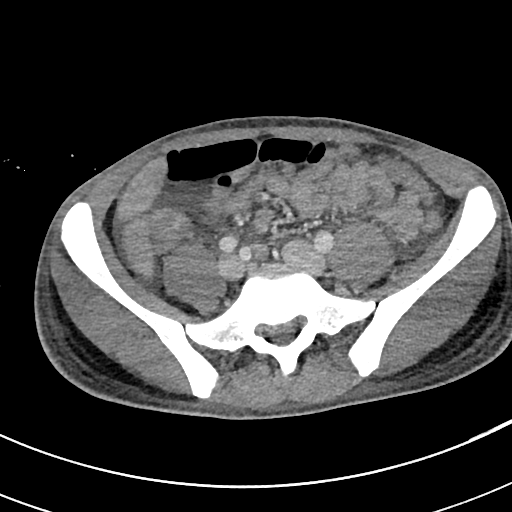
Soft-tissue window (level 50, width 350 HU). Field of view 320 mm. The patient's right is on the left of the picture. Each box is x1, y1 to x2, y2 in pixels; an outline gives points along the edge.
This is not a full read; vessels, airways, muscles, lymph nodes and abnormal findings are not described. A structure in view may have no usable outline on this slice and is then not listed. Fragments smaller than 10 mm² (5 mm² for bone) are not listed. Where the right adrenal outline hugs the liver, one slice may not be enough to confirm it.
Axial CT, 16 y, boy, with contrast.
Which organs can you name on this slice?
Liver, large bowel and small bowel.
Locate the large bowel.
At x1=149 y1=207 x2=193 y2=252; outline [270, 136, 324, 141, 334, 148, 351, 144, 359, 147, 362, 153, 337, 163, 315, 179, 290, 181, 268, 178, 252, 195, 251, 207, 245, 213, 230, 213, 208, 225, 198, 219, 196, 210, 198, 203, 210, 194, 212, 182, 171, 184, 165, 180, 165, 155, 172, 148, 246, 137, 261, 141]; outline [381, 153, 388, 153, 408, 162, 430, 186, 435, 195, 436, 206, 442, 217, 442, 224, 435, 233, 426, 235, 422, 232, 421, 229, 427, 216, 419, 192, 415, 189, 402, 187, 394, 182, 376, 158].
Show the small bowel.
At x1=250 y1=243 x2=269 y2=261; x1=252 y1=209 x2=275 y2=235; outline [359, 160, 367, 160, 372, 166, 377, 164, 398, 192, 417, 193, 417, 207, 424, 217, 413, 240, 398, 242, 378, 216, 356, 205, 327, 207, 318, 217, 303, 218, 282, 197, 266, 189, 268, 181, 313, 182, 327, 176, 340, 164, 345, 163, 351, 168].
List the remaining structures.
- Liver: outline [158, 156, 163, 157, 164, 173, 161, 187, 147, 211, 154, 265, 153, 274, 146, 277, 134, 272, 127, 262, 121, 242, 117, 204, 133, 176]
- Bone: outline [478, 186, 485, 188, 491, 198, 496, 214, 493, 225, 475, 247, 400, 316, 383, 344, 377, 367, 366, 376, 359, 374, 349, 352, 372, 321, 375, 308, 333, 334, 318, 332, 298, 354, 293, 370, 286, 374, 273, 355, 258, 352, 248, 344, 234, 350, 218, 349, 200, 344, 186, 334, 188, 343, 217, 373, 210, 394, 204, 398, 194, 395, 181, 364, 154, 329, 90, 279, 72, 259, 61, 238, 62, 223, 68, 211, 77, 203, 86, 203, 103, 260, 119, 287, 147, 310, 179, 322, 185, 331, 187, 324, 210, 322, 222, 315, 239, 297, 245, 283, 256, 276, 272, 280, 304, 273, 333, 296, 373, 301, 376, 308, 382, 300, 418, 280, 438, 262, 453, 239, 469, 191] with a hole [299, 314, 307, 318, 307, 323, 287, 346, 270, 344, 254, 333, 259, 323, 273, 325]
- Body surface (skin): outline [245, 116, 323, 116, 350, 120, 455, 154, 488, 174, 510, 208, 510, 346, 477, 371, 433, 389, 318, 413, 269, 419, 223, 419, 140, 409, 95, 397, 66, 379, 48, 359, 40, 343, 34, 316, 38, 258, 46, 232, 60, 206, 88, 179, 162, 136, 208, 122]